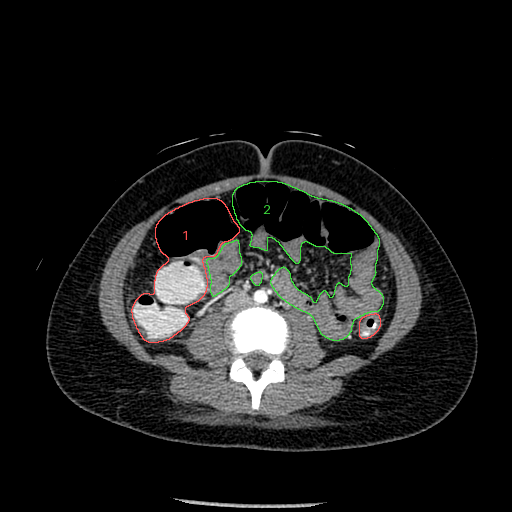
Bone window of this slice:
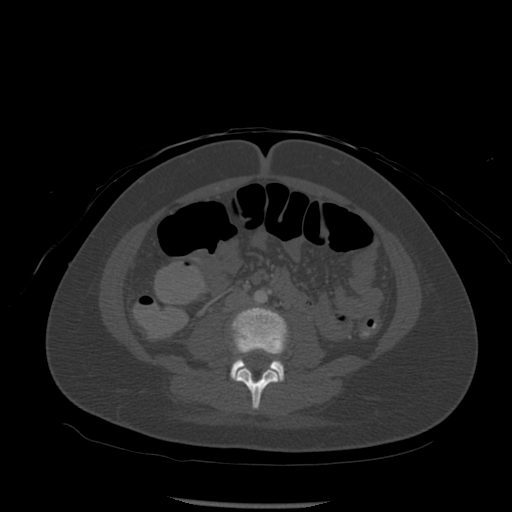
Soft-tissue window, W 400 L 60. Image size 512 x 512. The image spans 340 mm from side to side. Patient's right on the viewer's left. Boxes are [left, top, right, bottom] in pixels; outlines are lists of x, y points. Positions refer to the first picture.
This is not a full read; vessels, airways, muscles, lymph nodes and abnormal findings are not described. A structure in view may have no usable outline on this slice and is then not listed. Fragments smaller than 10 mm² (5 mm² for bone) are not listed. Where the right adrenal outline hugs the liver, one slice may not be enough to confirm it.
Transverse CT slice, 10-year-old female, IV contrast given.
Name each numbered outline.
1: large intestine
2: small intestine
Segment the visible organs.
Small intestine: outline 236,239 239,243 239,252 242,261 241,265 229,277 228,286 221,292 212,296 210,292 211,280 206,260 208,258 215,257 225,243 231,242; outline 255,181 282,182 312,196 341,203 360,214 377,234 376,272 371,283 382,294 383,304 378,311 356,318 351,331 343,339 332,340 322,335 313,318 282,299 270,280 283,266 289,271 294,285 314,302 323,290 331,297 338,282 345,286 348,284 351,254 333,253 324,246 305,241 300,247 300,260 295,263 271,237 267,238 267,250 250,246 252,235 236,219 232,194 237,187; [250, 271, 262, 285]
Large intestine: outline 203,198 221,200 239,232 223,242 214,256 203,258 206,291 198,301 185,308 189,317 186,325 169,339 148,342 138,332 131,309 141,294 154,292 156,272 168,260 156,242 156,224 175,208; outline 374,313 378,314 380,318 380,326 378,330 370,337 361,338 359,336 360,319 366,315
Skeleton: outline 238,358 240,358 243,361 245,366 251,372 252,379 254,381 257,381 261,377 262,373 269,367 273,360 278,360 283,366 283,380 274,383 271,382 262,390 259,399 259,405 257,408 252,407 252,395 246,385 243,382 236,381 230,377 232,364; outline 258,306 276,312 285,322 286,336 283,343 284,347 279,353 267,353 259,349 243,353 236,347 233,335 235,330 232,328 232,322 243,310
Outer skin contour: outline 290,138 305,138 333,146 372,168 408,200 445,251 469,300 477,335 473,375 454,409 425,431 397,441 329,451 266,451 209,447 152,437 94,415 71,401 57,385 48,364 48,317 66,270 111,205 149,170 202,144 216,140 243,140 267,149